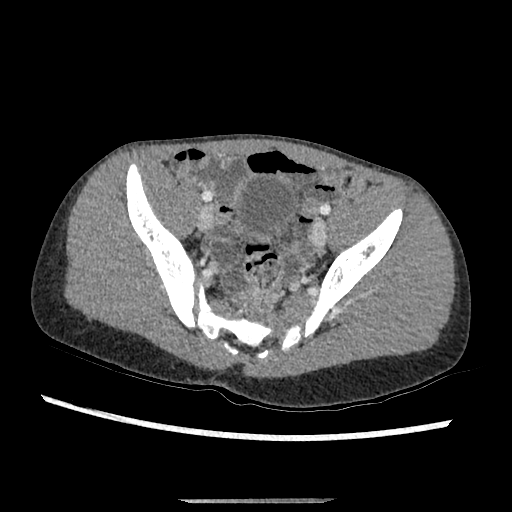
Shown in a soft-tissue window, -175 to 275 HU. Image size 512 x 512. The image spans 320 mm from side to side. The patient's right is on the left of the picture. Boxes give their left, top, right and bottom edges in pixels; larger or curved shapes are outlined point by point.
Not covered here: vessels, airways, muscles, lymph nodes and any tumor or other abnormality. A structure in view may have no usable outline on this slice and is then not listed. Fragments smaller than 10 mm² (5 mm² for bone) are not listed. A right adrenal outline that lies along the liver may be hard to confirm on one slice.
Axial CT image, 10 y, boy, with intravenous contrast.
Outlined structures:
Small bowel at outline (189, 146) (217, 157) (278, 149) (321, 171) (295, 190) (281, 176) (267, 172) (252, 173) (239, 184) (233, 199) (232, 220) (243, 235) (240, 266) (248, 290) (245, 301) (240, 305) (226, 297) (218, 269) (205, 244) (216, 215) (213, 192) (179, 181) (168, 166) (168, 160) (175, 152). Large bowel: outline (341, 168) (361, 173) (366, 186) (345, 199) (327, 201) (322, 205) (309, 229) (309, 240) (315, 253) (314, 263) (279, 290) (277, 302) (266, 315) (255, 314) (251, 308) (252, 285) (245, 276) (242, 263) (246, 240) (268, 238) (279, 233) (296, 213) (299, 189) (318, 176). The bladder is at outline (255, 174) (274, 174) (280, 177) (289, 186) (295, 199) (294, 211) (286, 223) (275, 233) (263, 237) (252, 237) (246, 234) (234, 221) (234, 203) (238, 191) (243, 182). Bone: outline (132, 164) (137, 168) (146, 199) (154, 215) (181, 244) (192, 264) (194, 303) (191, 309) (195, 324) (193, 326) (187, 326) (174, 311) (151, 253) (131, 224) (127, 209) (126, 178); outline (200, 285) (203, 287) (205, 301) (209, 306) (210, 311) (215, 315) (227, 320) (243, 319) (249, 322) (257, 323) (269, 328) (270, 332) (254, 345) (240, 340) (232, 331) (223, 327) (218, 330) (216, 337) (209, 338) (198, 325) (198, 314) (200, 311) (198, 294); left=224, top=344, right=237, bottom=354; left=258, top=350, right=268, bottom=358; outline (296, 326) (298, 326) (300, 329) (299, 339) (289, 347) (283, 349) (282, 344) (288, 330); outline (396, 209) (401, 210) (402, 219) (393, 241) (382, 258) (328, 309) (317, 327) (310, 334) (305, 335) (306, 321) (314, 310) (322, 282) (334, 260) (343, 251) (370, 234). The body surface (skin) is at outline (221, 134) (262, 134) (306, 140) (395, 170) (417, 182) (453, 228) (466, 263) (470, 321) (467, 341) (458, 361) (436, 377) (376, 399) (324, 407) (286, 408) (252, 401) (217, 387) (172, 383) (140, 375) (72, 349) (47, 335) (32, 309) (32, 280) (54, 215) (76, 182) (106, 155) (130, 142) (185, 140).